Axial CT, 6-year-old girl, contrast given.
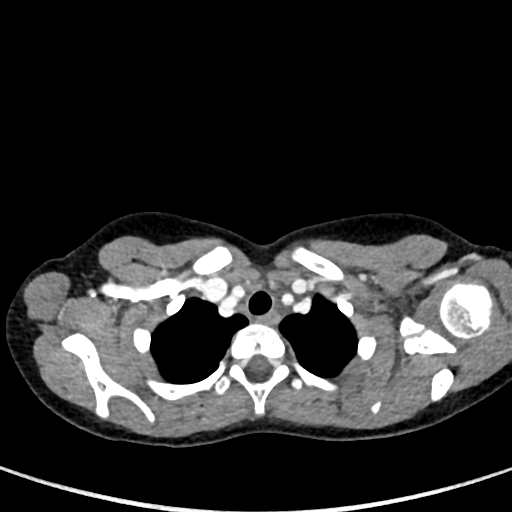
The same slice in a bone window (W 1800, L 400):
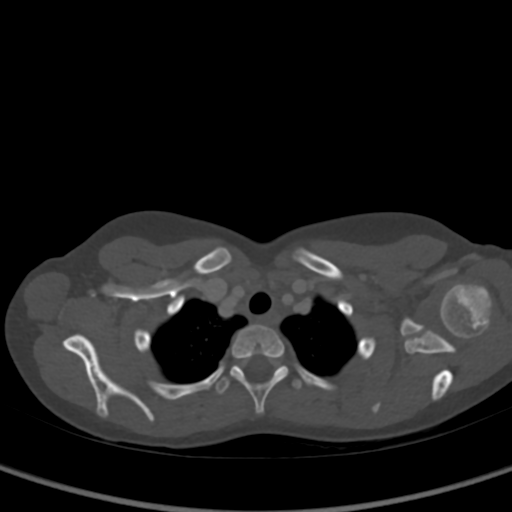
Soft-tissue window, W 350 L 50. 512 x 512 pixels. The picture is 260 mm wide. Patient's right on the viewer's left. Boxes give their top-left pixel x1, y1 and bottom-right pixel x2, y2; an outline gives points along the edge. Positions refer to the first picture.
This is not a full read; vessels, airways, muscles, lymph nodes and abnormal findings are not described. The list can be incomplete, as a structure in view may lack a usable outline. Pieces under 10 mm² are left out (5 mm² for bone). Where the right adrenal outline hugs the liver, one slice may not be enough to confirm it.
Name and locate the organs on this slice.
| Organ or tissue | Where |
|---|---|
| Vertebral canal | outline [257, 354, 263, 355, 273, 367, 273, 370, 268, 379, 259, 382, 251, 382, 244, 374, 243, 369, 250, 359] |
| Right lung | outline [192, 298, 212, 304, 224, 319, 240, 315, 247, 322, 233, 333, 212, 372, 198, 381, 176, 383, 163, 375, 152, 353, 152, 336, 159, 326, 179, 312] |
| Left lung | outline [317, 297, 334, 306, 343, 315, 355, 336, 355, 352, 332, 375, 319, 375, 307, 369, 300, 362, 291, 341, 280, 328, 284, 319, 289, 316, 307, 315, 312, 310] |
| Esophagus | x1=257 y1=310 x2=281 y2=325 |
| Bone | outline [74, 334, 81, 334, 93, 344, 101, 369, 112, 381, 137, 396, 149, 408, 154, 417, 152, 421, 148, 419, 142, 409, 131, 399, 118, 394, 110, 395, 108, 397, 106, 401, 108, 414, 106, 416, 102, 416, 96, 411, 97, 402, 95, 392, 89, 382, 81, 358, 73, 352, 68, 351, 62, 345, 62, 342, 66, 338]; x1=134 y1=329 x2=150 y2=352; outline [221, 363, 224, 368, 216, 381, 219, 382, 223, 377, 228, 380, 227, 387, 221, 393, 219, 393, 216, 390, 216, 383, 214, 382, 207, 389, 201, 389, 176, 399, 167, 399, 157, 393, 149, 384, 150, 381, 172, 385, 195, 384, 201, 382, 215, 372, 219, 368]; x1=166 y1=296 x2=184 y2=314; outline [217, 247, 225, 248, 229, 252, 231, 260, 220, 269, 209, 274, 198, 273, 193, 267, 194, 264, 202, 256]; outline [234, 365, 237, 365, 241, 368, 245, 379, 252, 385, 263, 384, 267, 382, 272, 377, 274, 371, 278, 366, 284, 365, 287, 367, 287, 375, 276, 383, 265, 397, 263, 411, 261, 413, 256, 412, 254, 400, 245, 386, 230, 375, 230, 369]; outline [254, 324, 270, 328, 276, 333, 283, 344, 284, 351, 282, 355, 276, 358, 269, 358, 260, 352, 256, 352, 248, 358, 236, 358, 232, 354, 232, 346, 238, 333, 241, 330]; outline [300, 248, 330, 261, 340, 270, 342, 273, 342, 277, 340, 279, 329, 279, 306, 267, 293, 257, 295, 252]; x1=296 y1=365 x2=333 y2=390; x1=336 y1=297 x2=353 y2=316; x1=358 y1=337 x2=375 y2=359; x1=400 y1=318 x2=423 y2=336; outline [427, 330, 430, 330, 442, 337, 451, 344, 455, 348, 455, 350, 453, 352, 437, 352, 430, 354, 423, 354, 418, 351, 409, 353, 406, 351, 404, 347, 404, 342, 408, 338, 421, 336]; outline [443, 369, 447, 369, 451, 372, 453, 377, 452, 382, 441, 397, 437, 399, 432, 399, 431, 390, 433, 377]; outline [457, 284, 482, 286, 488, 293, 491, 302, 488, 316, 489, 323, 484, 334, 479, 338, 455, 335, 447, 328, 442, 320, 440, 315, 442, 300, 446, 293] |
| Body surface (skin) | outline [149, 211, 202, 220, 260, 241, 336, 218, 406, 213, 433, 220, 471, 241, 508, 248, 511, 252, 510, 384, 434, 427, 384, 440, 335, 442, 260, 433, 200, 447, 167, 448, 109, 441, 87, 433, 52, 412, 30, 389, 6, 343, 4, 320, 18, 288, 35, 268, 72, 250, 112, 220] |